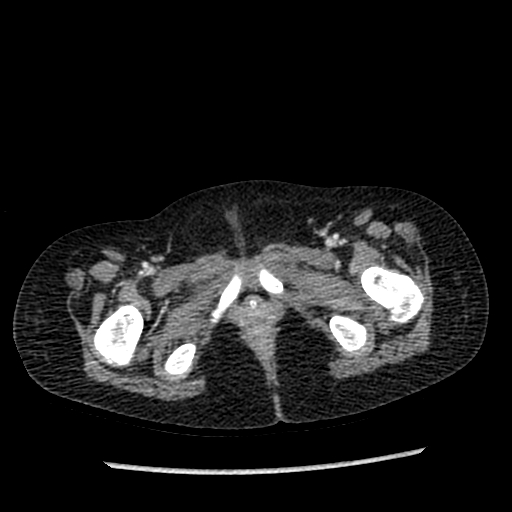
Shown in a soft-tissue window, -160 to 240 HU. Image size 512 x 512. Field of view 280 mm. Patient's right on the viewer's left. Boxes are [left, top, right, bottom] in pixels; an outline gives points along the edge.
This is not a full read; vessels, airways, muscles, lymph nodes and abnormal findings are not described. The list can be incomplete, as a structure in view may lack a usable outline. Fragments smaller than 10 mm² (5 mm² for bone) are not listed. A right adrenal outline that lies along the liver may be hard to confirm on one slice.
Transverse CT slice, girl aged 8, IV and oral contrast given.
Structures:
The upper right femur is at [93, 305, 143, 366]. The rectum is at [247, 321, 274, 346]. The upper left femur is at [361, 266, 423, 322]. Remaining bones at [165, 343, 195, 374]; outline 234,277 237,277 240,281 239,290 236,296 226,307 219,312 217,318 214,320 215,318 213,313 219,307 222,293; [259, 270, 282, 293]; [329, 316, 365, 350]. Body surface (skin): outline 245,180 277,180 313,186 401,188 425,196 441,206 471,242 487,285 487,326 473,358 439,383 376,409 325,421 246,430 195,429 143,421 63,399 34,380 16,344 14,310 28,271 50,244 85,226 144,218 192,192.